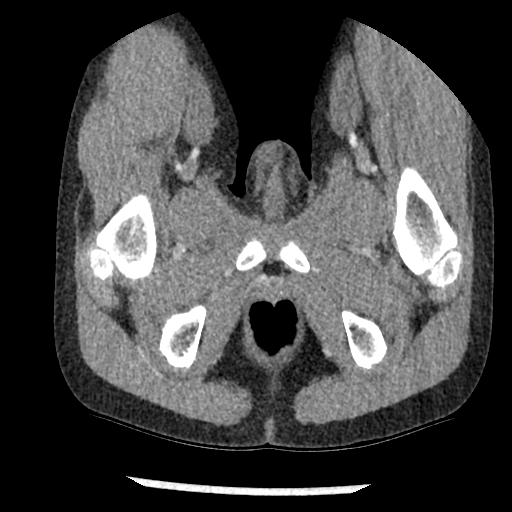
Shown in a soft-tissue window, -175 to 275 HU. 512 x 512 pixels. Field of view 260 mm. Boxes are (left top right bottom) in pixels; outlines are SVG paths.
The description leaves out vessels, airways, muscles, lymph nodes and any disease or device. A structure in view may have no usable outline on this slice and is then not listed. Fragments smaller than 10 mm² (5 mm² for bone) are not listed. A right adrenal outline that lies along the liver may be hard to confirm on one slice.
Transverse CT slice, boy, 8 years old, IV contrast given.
On this slice:
- Rectum: outline M280 297L291 298L296 303L300 318V333L297 342L292 348L278 357L268 358L262 355L252 343L247 324V309L250 302L255 298L273 299Z
- Prostate: (256 275 289 296)
- Gonad (testis): (255 141 278 165)
- Right proximal femur: outline M139 195L147 202L155 231L156 249L151 267L142 277H130L116 267L105 277L97 276L90 264V257L99 246L96 242L97 236L123 207Z
- Left proximal femur: outline M408 168L415 171L430 190L457 239L453 249L460 252L462 258L456 277L445 285L430 283L428 269L420 274L414 272L403 260L394 237L398 187Z
- Other bones: (159 306 206 367); (235 239 265 270); (279 242 309 272); (341 311 386 368)
- Skin surface: outline M174 16L188 21L203 40L233 107L240 142L246 151L269 141L282 142L299 151L307 147L312 105L322 68L336 33L349 22L367 26L403 47L432 71L464 108L485 145L490 164L494 228L493 306L490 342L483 369L467 398L448 416L405 435L337 450H223L144 433L95 413L74 395L58 361L53 317L58 191L72 107L82 76L98 55L132 32Z